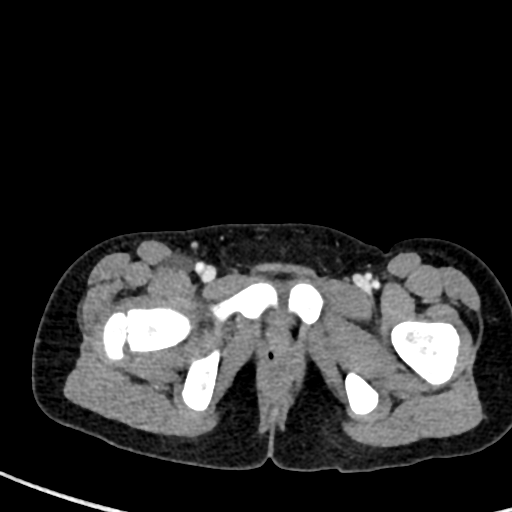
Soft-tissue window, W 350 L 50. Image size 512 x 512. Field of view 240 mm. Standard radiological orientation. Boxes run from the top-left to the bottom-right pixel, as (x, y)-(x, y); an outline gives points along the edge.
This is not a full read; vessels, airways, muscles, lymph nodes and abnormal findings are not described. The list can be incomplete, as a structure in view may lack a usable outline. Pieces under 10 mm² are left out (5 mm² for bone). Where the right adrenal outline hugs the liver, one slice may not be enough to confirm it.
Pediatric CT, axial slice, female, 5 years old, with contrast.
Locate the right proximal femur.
Outline (154, 308) (166, 308) (184, 314) (190, 322) (190, 331) (187, 336) (169, 347) (148, 351) (134, 351) (126, 341) (122, 345) (122, 358) (109, 359) (103, 343) (104, 328) (108, 319) (116, 312) (124, 310).
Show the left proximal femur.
Outline (401, 322) (447, 323) (454, 327) (459, 338) (459, 348) (452, 373) (447, 381) (437, 384) (428, 381) (399, 355) (392, 343) (391, 331).
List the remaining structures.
Other bones: (182, 351)-(219, 410); outline (257, 283) (266, 283) (270, 285) (276, 294) (276, 302) (274, 304) (270, 303) (267, 305) (257, 317) (249, 318) (239, 311) (233, 311) (223, 319) (219, 318) (215, 314) (215, 307) (252, 284); (289, 283)-(322, 323); (345, 373)-(377, 414)
Skin surface: outline (272, 222) (326, 226) (383, 246) (411, 238) (436, 238) (455, 243) (477, 256) (510, 293) (510, 434) (469, 455) (365, 473) (301, 472) (270, 466) (239, 472) (216, 472) (123, 453) (56, 422) (42, 410) (34, 396) (31, 381) (34, 340) (54, 287) (81, 254) (106, 239) (127, 233) (225, 223)